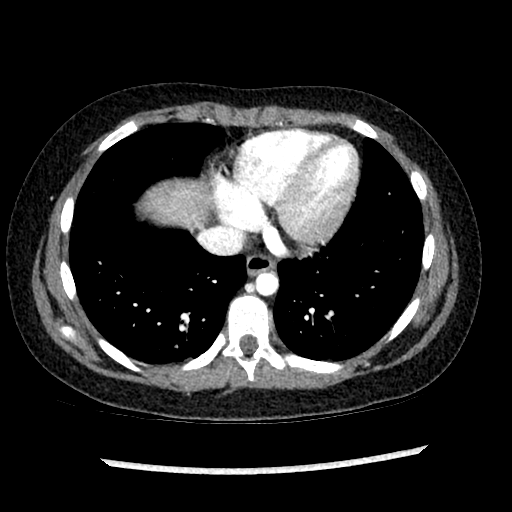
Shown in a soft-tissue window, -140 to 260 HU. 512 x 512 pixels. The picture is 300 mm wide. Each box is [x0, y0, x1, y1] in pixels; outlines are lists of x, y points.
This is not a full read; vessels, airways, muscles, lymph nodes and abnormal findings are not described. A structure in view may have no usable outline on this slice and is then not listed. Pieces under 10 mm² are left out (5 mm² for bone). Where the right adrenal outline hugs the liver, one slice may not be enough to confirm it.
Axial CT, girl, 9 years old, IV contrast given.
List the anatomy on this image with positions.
Spinal canal: [239, 334, 258, 353]
Right lung: outline 161,124 207,124 221,129 223,137 203,156 194,173 169,173 142,187 127,204 129,220 154,232 184,232 212,256 242,256 245,280 229,298 223,322 204,351 197,355 191,351 182,353 175,343 173,349 177,351 167,360 145,361 123,351 90,320 78,294 70,264 70,236 74,229 78,195 100,157 121,140 with a hole 183,311 191,312 187,344 185,335 177,329 178,316
Left lung: outline 368,138 399,165 419,203 423,227 419,274 411,296 399,314 366,349 344,359 305,357 283,341 274,320 274,305 280,291 278,265 285,260 299,263 308,260 311,263 316,257 322,258 321,250 337,234 356,201 364,169 364,141 with a hole 311,305 316,309 313,327 303,318 with a hole 330,306 336,313 332,317 335,335 323,316
Heart: outline 278,128 334,134 347,140 359,159 353,198 337,229 323,244 296,254 265,251 231,231 217,217 211,196 211,173 218,158 241,138
Esophagus: outline 253,254 259,254 268,257 271,261 271,266 269,269 251,276 249,275 247,270 247,259 250,255
Liver: outline 204,176 208,176 211,203 211,216 204,225 189,228 161,225 140,217 135,212 139,198 155,184 173,178 200,178
Bones: outline 69,198 73,201 73,212 69,228 65,232 61,228 60,217 64,204; outline 63,262 69,268 75,287 75,292 71,298 65,292 61,281 60,266; [61, 326, 73, 336]; outline 131,121 136,126 136,129 134,131 122,137 105,149 99,149 100,144 111,133; outline 100,340 107,342 119,350 138,368 138,370 131,369 123,365 107,354 101,347 99,343; outline 220,334 223,335 225,342 207,364 195,369 183,369 183,367 186,364 207,351; outline 245,295 254,296 265,305 268,313 268,343 282,359 294,355 309,360 337,364 340,367 333,372 319,373 293,367 285,360 285,365 278,369 261,357 255,365 253,379 250,380 247,372 234,356 223,354 230,342 228,333 230,306 237,298 with a hole 247,333 254,335 258,342 258,348 253,355 254,358 250,361 242,360 239,357 242,354 239,339; [353, 120, 376, 137]; outline 416,299 419,300 419,303 412,318 398,334 390,339 389,338 394,325 408,306; outline 413,172 417,172 421,176 426,185 426,194 422,199 418,196 412,185 411,175; outline 429,235 431,235 434,239 434,254 431,263 426,268 423,264 422,258 424,244
Skin surface: outline 163,82 236,88 349,88 393,104 429,133 449,159 467,193 481,249 481,282 473,320 458,352 436,379 415,393 352,413 255,423 216,423 177,421 104,405 71,388 39,363 23,340 14,319 6,277 6,241 18,193 43,147 79,110 113,92